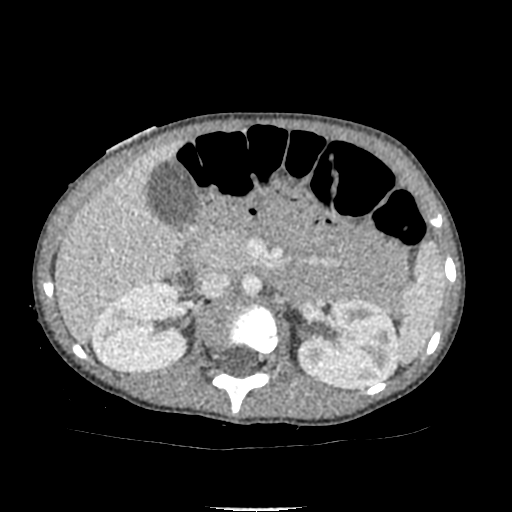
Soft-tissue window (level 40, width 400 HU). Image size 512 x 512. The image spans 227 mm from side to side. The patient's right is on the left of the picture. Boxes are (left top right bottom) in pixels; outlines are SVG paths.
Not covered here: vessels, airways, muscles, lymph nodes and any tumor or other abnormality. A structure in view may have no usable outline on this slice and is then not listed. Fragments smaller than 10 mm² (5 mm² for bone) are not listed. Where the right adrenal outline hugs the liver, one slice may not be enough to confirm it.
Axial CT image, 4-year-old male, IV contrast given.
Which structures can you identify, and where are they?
| Organ or tissue | Where |
|---|---|
| Vertebral canal | (218 344 257 377) |
| Liver | outline M178 141L170 156L155 161L148 168L142 183V199L147 211L175 234L177 244L171 269L159 279L139 283L113 297L96 315L88 338L80 342L64 321L56 292V263L66 232L79 211L124 169L145 154Z |
| Gallbladder | outline M162 160L176 162L187 173L197 190L198 203L195 215L190 222L182 226H170L157 220L148 209L144 199L146 176L151 167Z |
| Spleen | outline M426 240L434 241L439 251L444 274L443 295L437 317L425 343L408 363L403 364L399 352L402 296L406 286L414 277L416 257Z |
| Pancreas | (197 231 255 270) |
| Duodenum | (171 252 207 294); (244 266 285 285) |
| Small bowel | outline M279 175L300 186L333 216L365 221L374 232L407 250L410 275L402 289L398 317H393L375 303L358 298H319L293 307L279 290L286 274V264L292 257L285 255L282 245L268 246L258 235L219 230L205 235L193 249L183 250L180 247L179 235L195 219L202 192L233 201H246L261 191L269 190Z |
| Large bowel | outline M253 122L312 130L372 150L393 168L398 182L415 196L428 224L426 236L414 247L402 245L376 231L368 219L347 218L328 211L304 186L282 172L274 177L268 188L258 190L248 199L202 190L174 156L182 143L197 134L239 128Z |
| Right kidney | outline M154 282L173 288L176 303L169 316L151 321L152 330H177L185 339V352L173 363L153 370L123 371L106 365L92 346V331L97 318L119 295Z |
| Left kidney | outline M344 300H358L377 306L388 315L394 326L397 362L391 375L378 383L360 388L340 387L309 374L300 363L299 348L309 337L327 340L336 346L339 344L342 330L331 307Z |
| Bone | (44 282 53 296); (73 344 86 358); outline M256 373L266 374L268 376L267 382L260 387L250 389L242 399L239 409L235 412L232 410V403L227 391L212 383L214 378L220 374H226L235 378L243 379Z; (231 307 277 353); (367 383 385 394); (427 332 439 354); (431 215 441 226); (445 257 453 281) |
| Body surface (skin) | outline M222 114L256 117L302 115L353 122L392 137L422 166L455 226L463 256L465 285L463 308L453 340L438 365L415 388L365 415L338 424H233L157 411L132 403L87 380L51 344L36 314L32 274L42 228L59 198L89 166L126 138L155 126Z |